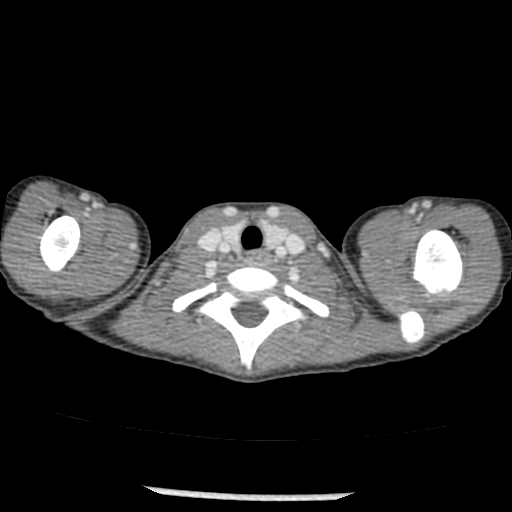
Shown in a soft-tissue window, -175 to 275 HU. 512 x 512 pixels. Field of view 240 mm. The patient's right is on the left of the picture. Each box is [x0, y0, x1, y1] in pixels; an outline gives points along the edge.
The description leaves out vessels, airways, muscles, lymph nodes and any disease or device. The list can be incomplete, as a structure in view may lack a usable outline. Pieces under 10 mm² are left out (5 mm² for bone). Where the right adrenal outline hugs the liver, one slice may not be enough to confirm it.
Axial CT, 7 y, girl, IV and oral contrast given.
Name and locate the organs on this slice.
Vertebral canal at [231, 300, 268, 327]. Esophagus at [245, 250, 272, 266]. Bone: [40, 216, 80, 271]; outline 212,282 216,285 216,289 214,291 209,292 194,300 180,311 175,311 173,309 173,303 177,298 189,292 203,288; outline 224,292 229,292 238,299 229,309 234,319 245,328 254,328 265,319 269,310 262,302 273,295 288,304 290,303 300,311 303,317 289,321 274,329 257,347 249,368 242,362 240,351 231,332 199,310 204,304 219,297; [227, 267, 276, 293]; outline 286,285 324,304 328,309 328,314 326,316 321,316 293,297 287,295 284,292 284,287; [400, 311, 423, 342]; [413, 230, 462, 293]. The body surface (skin) is at outline 34,176 57,178 130,208 142,219 152,239 159,245 168,243 196,213 220,203 286,204 306,215 326,235 338,237 357,218 374,208 423,196 472,198 491,205 510,222 510,285 496,307 477,326 425,355 343,372 261,382 235,381 98,343 45,317 1,282 1,210 15,186.